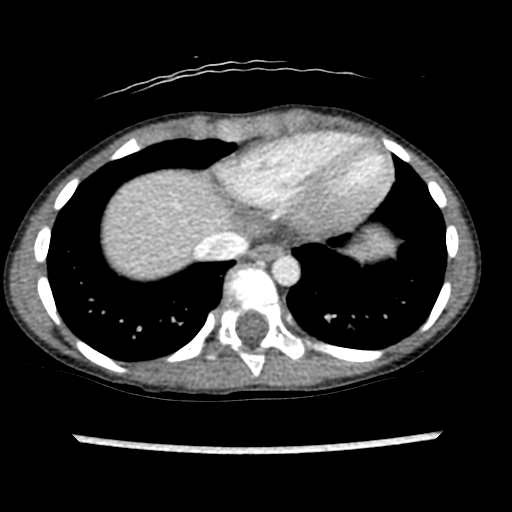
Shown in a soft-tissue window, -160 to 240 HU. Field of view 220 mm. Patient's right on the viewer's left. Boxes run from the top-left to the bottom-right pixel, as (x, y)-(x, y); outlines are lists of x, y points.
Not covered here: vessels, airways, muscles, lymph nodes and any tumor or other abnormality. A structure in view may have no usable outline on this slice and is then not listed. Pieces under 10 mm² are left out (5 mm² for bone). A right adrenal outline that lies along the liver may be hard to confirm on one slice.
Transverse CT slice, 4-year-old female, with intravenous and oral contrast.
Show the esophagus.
At (252, 243)-(284, 260).
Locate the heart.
Outline (308, 131) (371, 137) (386, 149) (393, 167) (391, 181) (379, 201) (348, 230) (327, 239) (308, 237) (233, 203) (220, 188) (213, 172) (213, 166) (218, 162) (276, 138); 25.6 cm².
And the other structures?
- Spinal canal: (234, 312)-(268, 340)
- Right lung: outline (174, 140) (217, 140) (227, 149) (205, 165) (161, 166) (141, 171) (120, 182) (99, 214) (95, 234) (97, 250) (104, 267) (113, 276) (135, 285) (156, 285) (198, 264) (213, 264) (218, 269) (219, 299) (207, 312) (197, 332) (183, 344) (150, 357) (117, 358) (80, 337) (62, 316) (49, 276) (48, 253) (52, 232) (60, 212) (88, 178) (112, 162); 33.4 cm²
- Left lung: outline (396, 160) (408, 165) (419, 177) (441, 214) (445, 241) (441, 285) (425, 318) (408, 334) (378, 347) (341, 345) (306, 329) (290, 309) (288, 295) (301, 280) (334, 264) (350, 264) (364, 270) (399, 259) (406, 239) (382, 212) (396, 181); 26.5 cm²
- Liver: outline (174, 169) (209, 170) (219, 191) (230, 204) (272, 221) (275, 224) (273, 233) (266, 238) (254, 239) (230, 229) (217, 231) (194, 245) (195, 258) (191, 263) (170, 273) (139, 278) (119, 272) (108, 260) (102, 239) (104, 215) (112, 198) (124, 184) (135, 178); (340, 223)-(400, 263); 24.7 cm²
- Bones: (34, 228)-(49, 261); (38, 278)-(58, 323); (55, 180)-(77, 208); outline (78, 342) (85, 344) (93, 350) (107, 357) (117, 366) (124, 370) (115, 371) (92, 361) (85, 356) (79, 349) (77, 345); (112, 139)-(138, 158); outline (210, 314) (213, 315) (214, 319) (213, 327) (204, 337) (199, 352) (196, 355) (187, 359) (170, 361) (168, 359) (171, 356) (188, 344) (197, 335) (206, 323) (208, 316); (220, 310)-(240, 349); outline (249, 268) (261, 270) (271, 280) (277, 296) (276, 303) (279, 307) (280, 321) (285, 329) (298, 339) (303, 346) (303, 353) (299, 357) (294, 359) (278, 347) (272, 345) (263, 347) (261, 345) (269, 331) (269, 322) (266, 315) (253, 308) (244, 309) (242, 301) (236, 297) (236, 293) (234, 290) (231, 290) (230, 285) (240, 270); (241, 354)-(263, 375); outline (326, 345) (354, 350) (375, 351) (379, 352) (380, 354) (376, 358) (368, 361) (349, 361) (336, 357) (326, 351) (319, 349) (321, 346); (384, 140)-(409, 161); outline (446, 283) (448, 283) (450, 287) (447, 301) (433, 323) (428, 328) (424, 329) (423, 328) (430, 318) (430, 315) (440, 292); (428, 181)-(446, 206); (446, 226)-(458, 256)
- Skin surface: outline (285, 104) (331, 106) (370, 118) (424, 154) (454, 185) (477, 235) (480, 276) (469, 307) (442, 339) (399, 369) (343, 387) (306, 392) (206, 396) (146, 391) (84, 373) (51, 357) (26, 335) (1, 299) (1, 261) (28, 209) (57, 174) (109, 136) (153, 117) (192, 111) (244, 112)